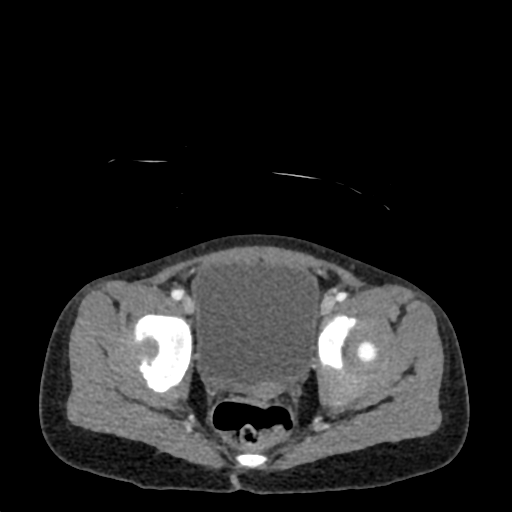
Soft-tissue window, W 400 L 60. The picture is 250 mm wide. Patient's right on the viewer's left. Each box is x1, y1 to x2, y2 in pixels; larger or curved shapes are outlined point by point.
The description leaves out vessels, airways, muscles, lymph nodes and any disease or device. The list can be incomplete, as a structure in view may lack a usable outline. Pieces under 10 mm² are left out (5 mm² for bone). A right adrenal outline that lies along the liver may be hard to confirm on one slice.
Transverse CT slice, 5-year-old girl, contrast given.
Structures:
The urinary bladder is at outline [268, 262, 299, 266, 316, 281, 318, 301, 309, 366, 301, 375, 281, 381, 251, 386, 212, 383, 201, 375, 198, 367, 198, 324, 192, 292, 194, 278, 211, 264]. Rectum at outline [229, 398, 248, 398, 264, 403, 287, 405, 294, 416, 290, 435, 284, 441, 263, 451, 243, 452, 234, 448, 214, 429, 210, 421, 214, 405]. Uterus and cervix at x1=252 y1=384 x2=285 y2=399. The left femoral head is at x1=357 y1=343 x2=375 y2=362. Other bones at outline [147, 315, 180, 318, 188, 326, 191, 338, 190, 358, 184, 374, 176, 384, 162, 392, 151, 388, 140, 370, 144, 360, 150, 365, 159, 352, 158, 342, 153, 337, 146, 336, 140, 340, 136, 339, 136, 325, 140, 319]; x1=238 y1=454 x2=265 y2=465; outline [338, 316, 345, 316, 348, 318, 353, 318, 355, 320, 354, 324, 347, 331, 340, 347, 342, 365, 338, 369, 330, 365, 324, 364, 321, 361, 318, 344, 320, 335, 325, 327]. Outer skin contour at outline [255, 233, 291, 236, 321, 244, 403, 278, 438, 304, 450, 321, 459, 343, 469, 399, 465, 439, 449, 462, 423, 475, 374, 488, 258, 495, 143, 488, 83, 471, 54, 453, 40, 426, 40, 379, 50, 336, 72, 297, 102, 276, 213, 238].